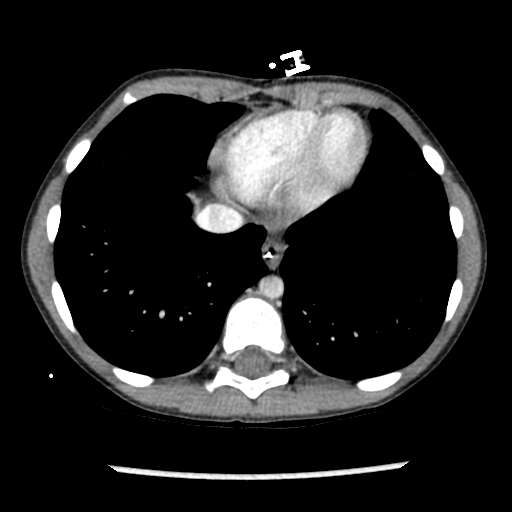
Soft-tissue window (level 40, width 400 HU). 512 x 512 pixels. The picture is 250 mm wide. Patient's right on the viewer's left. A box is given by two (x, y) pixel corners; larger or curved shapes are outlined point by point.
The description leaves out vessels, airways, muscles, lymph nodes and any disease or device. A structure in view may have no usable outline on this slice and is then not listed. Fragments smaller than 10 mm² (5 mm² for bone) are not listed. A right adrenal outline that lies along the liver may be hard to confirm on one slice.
Transverse CT slice, 6-year-old male, IV and oral contrast given.
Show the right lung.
Outline (160, 94) (184, 96) (202, 104) (236, 104) (242, 108) (240, 115) (216, 133) (207, 152) (205, 166) (201, 171) (189, 174) (191, 182) (181, 194) (187, 201) (189, 219) (208, 234) (231, 234) (247, 224) (260, 226) (265, 236) (259, 245) (259, 256) (267, 269) (229, 304) (219, 334) (207, 354) (190, 369) (172, 375) (151, 375) (126, 369) (109, 361) (92, 347) (74, 322) (56, 275) (54, 260) (54, 246) (62, 218) (62, 197) (70, 175) (103, 130) (129, 106).
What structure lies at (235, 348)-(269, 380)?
Spinal canal.
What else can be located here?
Left lung: outline (379, 111) (390, 116) (403, 129) (439, 177) (455, 241) (455, 275) (439, 328) (414, 359) (376, 375) (338, 377) (317, 369) (294, 346) (284, 320) (286, 285) (280, 265) (290, 246) (286, 240) (288, 229) (333, 198) (352, 191) (376, 135) (370, 115)
Heart: outline (326, 108) (349, 112) (365, 127) (362, 162) (352, 184) (342, 196) (299, 221) (279, 222) (242, 205) (226, 191) (216, 174) (215, 153) (220, 140) (234, 124) (260, 112)
Esophagus: (262, 239)-(283, 268)
Bones: (46, 206)-(60, 240); outline (54, 283) (57, 283) (61, 289) (71, 317) (73, 330) (71, 330) (64, 323) (57, 310) (52, 295) (52, 286); (66, 140)-(89, 171); (114, 369)-(151, 386); (126, 95)-(133, 101); outline (221, 368) (227, 368) (232, 373) (242, 376) (249, 380) (255, 380) (261, 377) (265, 377) (279, 370) (285, 372) (288, 375) (288, 378) (285, 383) (269, 387) (262, 391) (256, 397) (251, 398) (247, 396) (239, 388) (227, 384) (215, 386) (211, 390) (209, 390) (207, 386) (211, 385) (214, 382) (216, 375); outline (248, 298) (257, 298) (264, 301) (278, 315) (281, 329) (280, 339) (283, 343) (283, 347) (279, 352) (264, 349) (257, 344) (248, 344) (241, 349) (229, 353) (225, 350) (224, 338) (230, 311) (236, 304); outline (395, 372) (400, 375) (398, 379) (391, 385) (383, 389) (367, 391) (362, 389) (358, 385) (360, 382) (364, 380) (376, 378); (423, 146)-(443, 173); (446, 280)-(462, 319); (450, 207)-(463, 236)
Skin surface: outline (169, 68) (262, 76) (272, 80) (312, 72) (366, 80) (400, 98) (435, 137) (467, 184) (479, 209) (485, 232) (486, 267) (481, 290) (458, 337) (442, 359) (406, 391) (377, 407) (329, 418) (274, 423) (190, 420) (147, 411) (123, 400) (83, 369) (55, 338) (32, 298) (22, 270) (21, 239) (30, 206) (64, 146) (114, 90) (138, 74)